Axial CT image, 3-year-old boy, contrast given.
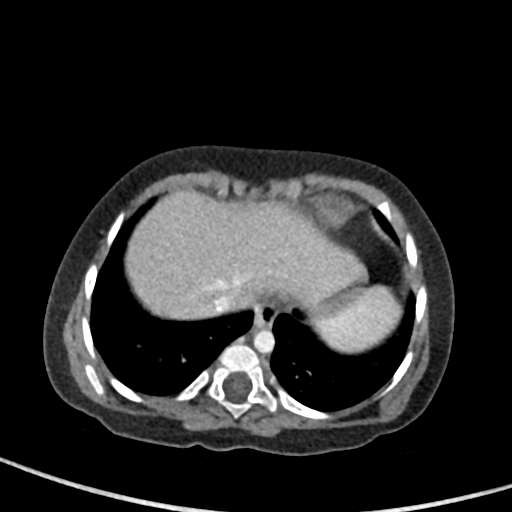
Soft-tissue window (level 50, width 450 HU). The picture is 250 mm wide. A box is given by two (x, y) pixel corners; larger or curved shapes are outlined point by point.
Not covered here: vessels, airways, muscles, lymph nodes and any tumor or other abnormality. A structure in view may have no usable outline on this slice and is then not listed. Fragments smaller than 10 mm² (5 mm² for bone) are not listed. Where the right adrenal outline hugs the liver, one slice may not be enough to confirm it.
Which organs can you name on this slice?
Spinal canal, right lung, left lung, esophagus, liver and spleen.
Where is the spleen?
Outline (376, 284) (390, 289) (401, 305) (402, 314) (395, 329) (367, 351) (343, 353) (329, 347) (318, 335) (313, 321) (343, 312).
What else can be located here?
Spinal canal: (223, 372)-(251, 403)
Right lung: outline (126, 228) (119, 278) (130, 305) (138, 311) (161, 322) (174, 323) (204, 322) (245, 313) (251, 317) (246, 331) (225, 345) (187, 385) (172, 393) (157, 395) (127, 385) (109, 368) (92, 336) (92, 297) (96, 281) (114, 241)
Left lung: outline (410, 305) (411, 330) (401, 361) (378, 389) (357, 403) (335, 410) (315, 409) (293, 397) (272, 370) (270, 360) (276, 345) (273, 327) (282, 314) (289, 315) (334, 354) (360, 358) (371, 357) (392, 344) (400, 335); (375, 214)-(391, 234)
Esophagus: (255, 302)-(277, 327)
Liver: outline (181, 191) (199, 192) (216, 202) (228, 204) (280, 202) (295, 206) (304, 211) (330, 240) (360, 260) (367, 271) (367, 282) (354, 283) (311, 305) (301, 305) (282, 293) (269, 292) (247, 307) (237, 307) (230, 295) (222, 295) (214, 302) (217, 312) (212, 316) (181, 319) (155, 313) (141, 301) (130, 282) (125, 266) (126, 251) (135, 230) (150, 210) (165, 196)
Bones: (82, 318)-(93, 356); (85, 266)-(96, 298); (86, 365)-(102, 393); (108, 215)-(123, 243); (111, 379)-(140, 401); (178, 372)-(207, 399); outline (233, 346) (247, 347) (254, 353) (258, 360) (257, 365) (261, 370) (263, 385) (275, 400) (274, 410) (271, 410) (263, 403) (252, 403) (248, 400) (253, 385) (250, 376) (243, 369) (231, 370) (221, 383) (221, 389) (224, 394) (222, 399) (223, 402) (233, 405) (249, 404) (242, 413) (234, 417) (223, 403) (210, 394) (209, 390) (214, 381) (214, 374) (218, 369) (226, 367) (222, 362) (222, 357) (226, 350); outline (280, 390) (300, 404) (312, 410) (320, 412) (324, 414) (326, 417) (311, 418) (291, 411) (283, 405) (280, 399); (378, 202)-(390, 218); outline (410, 352) (411, 360) (406, 370) (399, 380) (391, 388) (387, 390) (394, 380) (394, 375) (396, 371); (406, 235)-(416, 266); (416, 288)-(426, 321)
Skin surface: outline (196, 145) (312, 150) (350, 156) (390, 172) (414, 195) (441, 240) (454, 292) (453, 335) (447, 365) (431, 400) (414, 420) (359, 447) (320, 455) (285, 456) (250, 450) (157, 447) (133, 443) (114, 435) (73, 408) (56, 392) (44, 362) (44, 317) (56, 272) (72, 238) (101, 197) (130, 169) (161, 152)